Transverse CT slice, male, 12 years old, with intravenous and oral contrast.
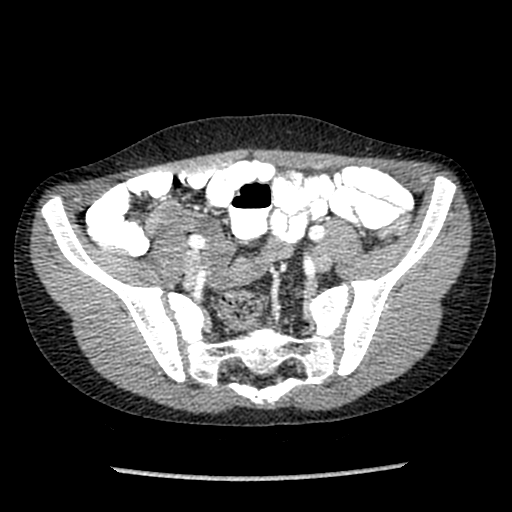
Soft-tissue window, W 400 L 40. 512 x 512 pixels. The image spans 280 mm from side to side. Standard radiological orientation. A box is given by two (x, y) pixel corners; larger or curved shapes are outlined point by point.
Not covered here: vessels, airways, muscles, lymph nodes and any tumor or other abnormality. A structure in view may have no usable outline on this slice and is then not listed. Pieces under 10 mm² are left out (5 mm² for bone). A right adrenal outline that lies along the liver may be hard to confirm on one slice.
Outlined structures:
| Organ or tissue | Where |
|---|---|
| Small intestine | outline (246, 159) (327, 175) (332, 179) (336, 172) (346, 167) (367, 166) (395, 178) (411, 193) (413, 205) (374, 229) (361, 227) (328, 210) (319, 219) (307, 222) (305, 232) (293, 244) (291, 255) (271, 264) (258, 277) (224, 290) (213, 289) (205, 281) (204, 247) (207, 240) (199, 233) (175, 227) (159, 229) (139, 255) (132, 255) (128, 249) (115, 243) (94, 239) (87, 233) (87, 209) (124, 180) (143, 174) (190, 170) |
| Large intestine | (95, 242)-(128, 256); (217, 290)-(265, 331); outline (407, 212) (412, 215) (411, 222) (407, 231) (402, 235) (392, 235) (380, 241) (376, 235) (378, 231) (390, 225) |
| Skeleton | outline (54, 197) (61, 200) (75, 236) (96, 265) (124, 284) (158, 287) (162, 291) (160, 299) (165, 314) (175, 328) (177, 349) (185, 376) (183, 381) (175, 380) (159, 364) (137, 326) (132, 325) (135, 322) (122, 299) (73, 265) (62, 253) (42, 214) (44, 205); outline (344, 284) (348, 287) (347, 304) (338, 326) (324, 338) (330, 342) (333, 370) (320, 383) (295, 385) (273, 402) (263, 399) (262, 403) (256, 403) (229, 386) (237, 383) (259, 391) (289, 378) (304, 382) (308, 378) (306, 365) (293, 355) (265, 374) (255, 373) (241, 359) (222, 359) (217, 364) (217, 383) (214, 386) (190, 373) (189, 344) (182, 337) (175, 312) (170, 307) (169, 293) (184, 295) (201, 310) (204, 319) (200, 340) (205, 344) (243, 339) (263, 329) (299, 340) (318, 335) (317, 324) (308, 307) (311, 301) (326, 290); outline (438, 176) (449, 180) (455, 186) (442, 226) (424, 254) (392, 286) (366, 352) (357, 366) (348, 374) (340, 375) (337, 371) (345, 349) (343, 336) (346, 318) (354, 301) (351, 283) (360, 279) (380, 278) (403, 259) (422, 226) |
| Outer skin contour | outline (266, 113) (310, 116) (378, 140) (436, 152) (452, 159) (466, 172) (485, 210) (495, 246) (495, 270) (489, 303) (470, 345) (445, 375) (418, 395) (374, 413) (328, 423) (268, 428) (187, 425) (135, 416) (88, 397) (66, 381) (42, 355) (20, 306) (14, 277) (14, 241) (20, 215) (29, 196) (50, 176) (104, 158) (163, 128) (201, 118) |